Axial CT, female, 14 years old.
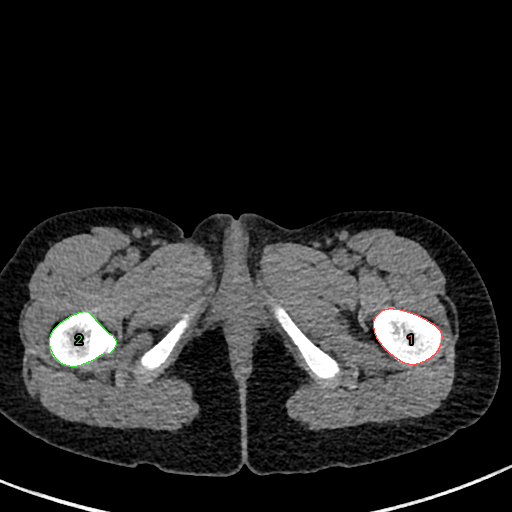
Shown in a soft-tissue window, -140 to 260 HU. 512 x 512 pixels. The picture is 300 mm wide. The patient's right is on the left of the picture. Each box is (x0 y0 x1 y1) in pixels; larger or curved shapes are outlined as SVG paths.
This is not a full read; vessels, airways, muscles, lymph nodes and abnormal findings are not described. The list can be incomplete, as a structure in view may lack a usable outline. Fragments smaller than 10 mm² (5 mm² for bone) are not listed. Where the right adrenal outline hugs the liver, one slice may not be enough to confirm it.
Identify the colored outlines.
1: left proximal femur
2: right proximal femur
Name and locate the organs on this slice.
Right proximal femur: outline M82 311H88L113 335L116 345L110 353H104L81 365L69 366L62 364L52 354L49 346L50 334L60 322Z
Left proximal femur: outline M388 308L416 314L434 324L442 335L436 353L425 361L416 364L404 363L390 354L376 338L373 328L375 316L381 310Z
Other bones: outline M182 320H185L186 325L183 328L166 358L159 365L153 368H148L143 365V356L158 344Z; outline M280 308L285 312L296 327L317 348L335 362L338 370L331 377L318 376L308 365L300 349L284 328L277 316V310Z
Skin surface: outline M99 206L142 208L186 229L215 214H256L288 227L304 226L334 214L356 210H393L426 218L446 231L464 250L489 294L497 321L501 355L499 381L493 399L475 422L439 443L370 465L314 473L259 475L243 471L223 477L178 475L152 467H123L95 461L45 443L0 414V270L25 236L44 220L63 212Z